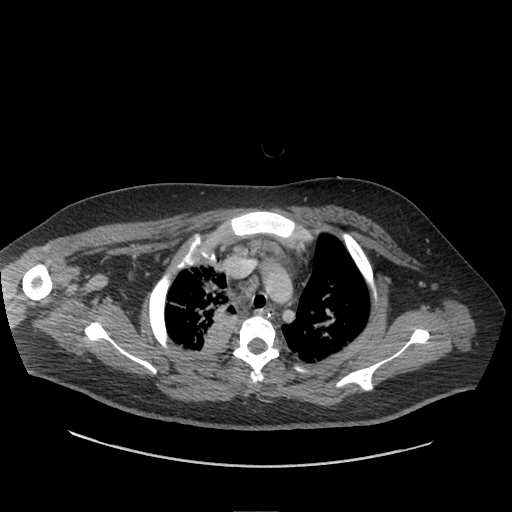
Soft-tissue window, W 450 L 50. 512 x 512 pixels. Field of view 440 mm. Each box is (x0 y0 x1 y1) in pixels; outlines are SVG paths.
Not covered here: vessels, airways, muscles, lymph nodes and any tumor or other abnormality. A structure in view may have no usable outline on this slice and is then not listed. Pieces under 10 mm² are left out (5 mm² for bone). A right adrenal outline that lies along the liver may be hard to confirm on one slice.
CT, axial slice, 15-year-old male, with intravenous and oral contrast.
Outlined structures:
Right lung at outline M201 267L209 271L208 277L202 280L201 286L205 292L203 297L205 298L209 295L215 299V302L211 301L204 307L195 309L199 316L198 322H204L207 326L205 330L201 329L203 338L201 347L192 349L174 341L169 335L166 328L165 312L167 304L175 306L177 304L168 300V292L179 273L183 270L190 271L192 268L199 269Z; (216 275 224 286). Vertebral canal at (248 338 266 352). The esophagus is at (257 307 274 318). The left lung is at outline M321 234L336 237L351 257L367 288L369 313L364 327L352 340L327 356L310 362L301 359L288 346L282 326L296 318L300 296L310 278L316 241Z with a hole M327 308L335 320L324 326L322 322L328 318L325 313Z. The bone is at (22 264 52 300); outline M93 322H97L118 347L130 355L146 361L155 369V372L122 353L109 340L102 337L96 340H91L87 336L85 329Z; (149 276 168 346); (231 212 294 237); outline M255 316H259L271 324L274 331L273 343L271 346L277 350L278 355L262 366L260 369L262 379L254 381L251 376L253 368L241 358L235 356L233 352L240 346V330L243 323Z with a hole M256 336L260 337L268 345V348L258 355L250 352L246 345L252 338Z; (297 368 302 371); outline M384 360L386 361L379 365L371 375L370 380L372 386L370 389H364L356 382H348L340 386L337 385V383L341 379L352 372L367 368Z; outline M345 234L350 236L363 252L371 268V283L365 277L350 253L344 239Z; outline M417 329H423L429 334V337L425 342L410 343L399 354L393 357L410 340L412 334Z. The body surface (skin) is at outline M332 176L374 182L408 199L498 297L503 307L499 332L483 372L471 389L375 425L240 431L198 427L128 413L37 377L27 369L16 345L1 293L0 249L62 208L90 196L145 184L277 185Z.